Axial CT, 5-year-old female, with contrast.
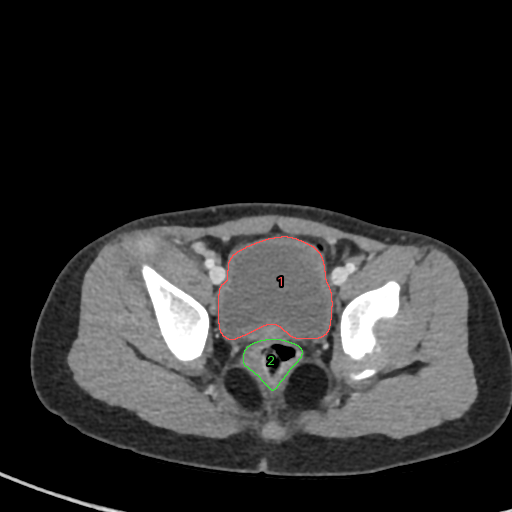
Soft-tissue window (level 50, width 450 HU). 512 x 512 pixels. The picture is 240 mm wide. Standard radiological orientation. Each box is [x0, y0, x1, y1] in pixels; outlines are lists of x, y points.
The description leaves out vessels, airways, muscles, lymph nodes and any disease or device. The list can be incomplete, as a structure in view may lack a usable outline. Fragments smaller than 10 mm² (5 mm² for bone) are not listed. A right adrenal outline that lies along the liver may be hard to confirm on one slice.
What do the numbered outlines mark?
1: bladder
2: rectum
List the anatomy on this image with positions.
Bladder: outline 281,236 296,238 313,246 322,257 332,301 328,331 318,338 295,338 279,326 267,324 235,339 226,338 219,329 218,294 221,284 227,279 230,258 246,246
Rectum: outline 265,339 285,340 298,345 302,350 301,357 273,390 243,363 243,353 246,347 254,342
Uterus with cervix: [258, 326, 284, 337]
Large bowel: [314, 240, 326, 254]
Bone: outline 145,265 192,297 206,311 208,330 203,349 197,357 191,360 181,360 168,347 161,333 142,273; outline 389,281 394,281 399,286 398,309 392,317 381,317 375,321 372,326 375,344 371,352 367,352 359,359 354,359 344,351 342,346 340,324 343,311 358,296 367,291 377,289; [352, 369, 374, 379]
Body surface (skin): outline 239,202 291,203 334,210 375,224 429,236 462,254 487,284 510,333 510,418 483,441 436,459 364,477 287,479 214,473 145,459 90,440 50,411 34,388 30,355 41,310 67,263 95,239 138,218